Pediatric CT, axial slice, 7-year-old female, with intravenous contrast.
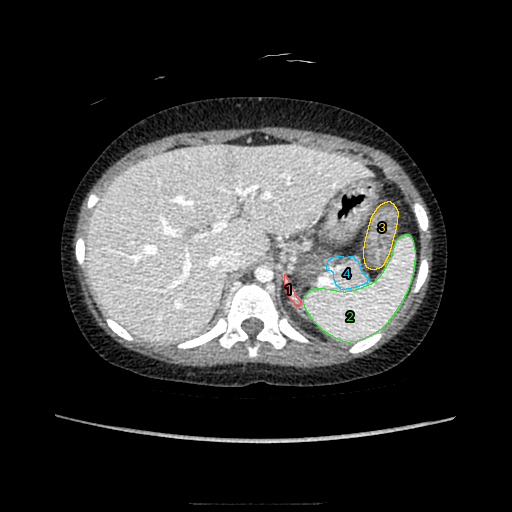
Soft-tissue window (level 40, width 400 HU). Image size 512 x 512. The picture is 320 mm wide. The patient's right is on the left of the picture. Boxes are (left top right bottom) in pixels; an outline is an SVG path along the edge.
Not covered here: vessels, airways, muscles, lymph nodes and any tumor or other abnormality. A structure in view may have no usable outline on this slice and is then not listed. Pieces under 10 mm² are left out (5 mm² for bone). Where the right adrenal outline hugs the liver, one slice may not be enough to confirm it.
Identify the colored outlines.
1: left adrenal gland
2: spleen
3: large intestine
4: pancreas
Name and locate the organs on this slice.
| Organ or tissue | Where |
|---|---|
| Liver | outline M212 144L304 147L356 162L366 167L372 176H359L344 183L332 194L311 225L292 233L272 235L267 250L260 258L230 271L225 276L215 311L200 330L175 341L142 338L113 320L94 291L87 266L92 218L109 186L130 168L165 152Z |
| Spinal canal | outline M250 318L258 319L262 324V328L254 335H249L242 328L241 325L245 320Z |
| Left adrenal gland | (284 274 300 306) |
| Spleen | outline M404 234H409L413 240V274L403 300L388 322L375 333L350 342L337 339L322 330L304 307L305 295L314 288L344 292L370 284L386 266L395 241Z |
| Stomach | outline M357 179L372 180L377 184L379 192L377 205L350 242L341 247L326 246L321 242V228L328 208L337 192L348 182Z |
| Pancreas | outline M335 256H353L358 261L362 272L368 278L367 282L356 287L340 289L334 282L333 273L330 270H327L325 266L327 261Z |
| Large intestine | outline M387 201L393 203L398 211L396 229L389 254L384 264L379 268L370 269L366 267L363 258V247L366 233L372 214L380 204Z |
| Bones | (76 239 84 262); (88 195 98 207); (107 319 131 339); outline M245 285H255L265 290L271 307L277 313V321L285 318L306 341L295 340L279 329L278 331L285 343L280 348H276L271 342L258 339L257 336L263 329L264 323L258 317L250 315L240 324L247 337L230 347H224L220 343V339L226 333L225 331L201 345L189 348L179 347L181 343L208 332L220 318L227 323L229 313L227 310L230 309L236 292Z; (249 347 257 356); outline M375 334H379L380 337L373 345L362 351L355 353L350 350L359 341Z; (414 204 427 230); (414 260 428 291) |
| Skin surface | outline M234 96L295 98L349 110L391 136L423 174L437 201L445 227V282L429 330L418 346L394 367L338 385L291 387L256 383L241 387H208L152 379L118 367L101 357L80 331L66 295L60 245L66 212L83 176L118 136L140 120L179 104Z |